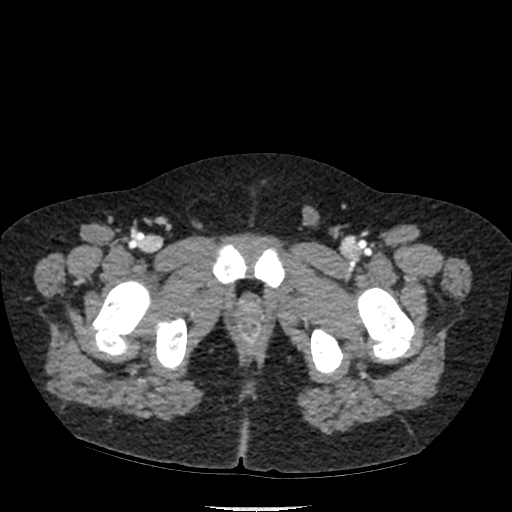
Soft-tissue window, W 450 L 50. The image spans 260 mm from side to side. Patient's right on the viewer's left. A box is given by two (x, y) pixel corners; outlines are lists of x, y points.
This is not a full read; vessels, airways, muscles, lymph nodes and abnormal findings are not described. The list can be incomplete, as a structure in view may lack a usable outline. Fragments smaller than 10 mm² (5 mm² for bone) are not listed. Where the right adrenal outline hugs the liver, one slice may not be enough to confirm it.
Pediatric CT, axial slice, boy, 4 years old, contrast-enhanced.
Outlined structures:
[{"structure": "rectum", "location": ["(238, 318)-(261, 343)"]},
{"structure": "prostate", "location": ["(238, 293)-(262, 316)"]},
{"structure": "gonad (testis)", "location": ["(302, 204)-(319, 225)"]},
{"structure": "right proximal femur", "location": ["outline (128, 281) (141, 284) (147, 290) (149, 301) (145, 311) (132, 330) (118, 335) (124, 344) (123, 351) (112, 354) (102, 351) (98, 347) (96, 340) (97, 329) (92, 323) (99, 314) (110, 291) (117, 285)"]},
{"structure": "left proximal femur", "location": ["outline (369, 289) (385, 291) (413, 325) (414, 332) (408, 341) (409, 347) (398, 356) (382, 358) (375, 355) (373, 351) (373, 347) (381, 341) (374, 339) (368, 332) (358, 305) (361, 295)"]},
{"structure": "other bones", "location": ["(156, 319)-(187, 368)", "(213, 245)-(246, 283)", "(254, 249)-(284, 287)", "(310, 329)-(342, 373)"]},
{"structure": "outer skin contour", "location": ["outline (257, 152) (310, 158) (342, 170) (379, 190) (457, 204) (479, 214) (510, 236) (510, 300) (489, 358) (460, 408) (415, 453) (378, 465) (321, 473) (205, 469) (149, 461) (99, 447) (77, 436) (54, 412) (34, 382) (1, 300) (1, 231) (26, 214) (56, 202) (131, 188) (206, 158)"]}]